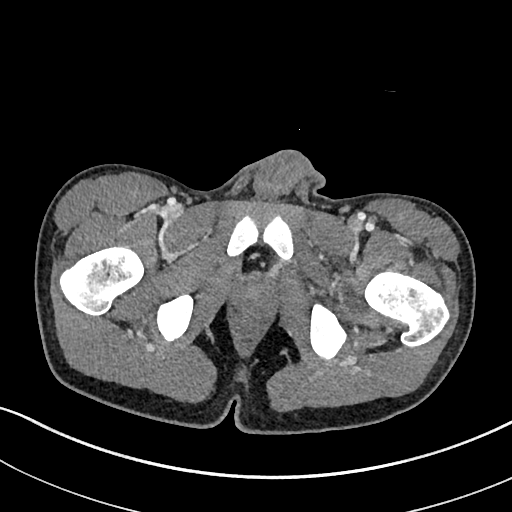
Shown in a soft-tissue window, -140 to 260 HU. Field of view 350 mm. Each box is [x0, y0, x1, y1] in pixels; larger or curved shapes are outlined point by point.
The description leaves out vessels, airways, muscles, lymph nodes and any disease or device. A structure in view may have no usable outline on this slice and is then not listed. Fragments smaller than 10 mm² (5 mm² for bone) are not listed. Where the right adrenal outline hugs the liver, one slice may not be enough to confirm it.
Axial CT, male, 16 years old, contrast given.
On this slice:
The right proximal femur is at outline 118,246 132,250 139,257 144,268 141,279 129,289 116,295 104,313 91,315 83,312 64,295 59,282 60,275 88,254. Prostate at outline 250,271 265,272 272,277 277,287 277,297 271,305 264,308 252,308 237,303 231,298 230,293 234,282 241,274. Rectum: outline 239,307 263,312 267,317 265,328 254,344 248,349 238,345 234,337 232,328 232,312. Left proximal femur: outline 388,271 411,276 441,295 449,317 442,329 429,341 416,346 404,344 400,337 409,329 409,326 405,322 375,310 368,304 364,295 367,284 377,274. The other bones are at outline 182,295 188,295 193,301 189,322 184,332 180,336 168,340 163,336 158,328 158,310 163,304; outline 245,217 248,217 254,223 257,229 257,238 254,242 246,247 240,253 236,255 230,255 228,253 228,244 230,238 236,225; outline 276,217 279,217 287,225 291,234 293,252 288,259 284,259 281,257 264,240 264,231 266,227; outline 316,304 330,311 335,316 345,333 345,340 340,348 332,357 328,359 319,355 313,349 310,341 310,321 312,309. Skin surface at outline 283,150 302,154 320,174 325,192 334,198 373,193 414,196 444,209 462,229 475,269 473,318 457,359 438,386 417,405 378,423 325,433 260,437 242,431 229,419 204,429 164,425 114,409 63,385 52,373 42,346 34,299 34,266 42,221 64,184 94,166 125,164 159,172 198,190 208,190 224,183 247,165.